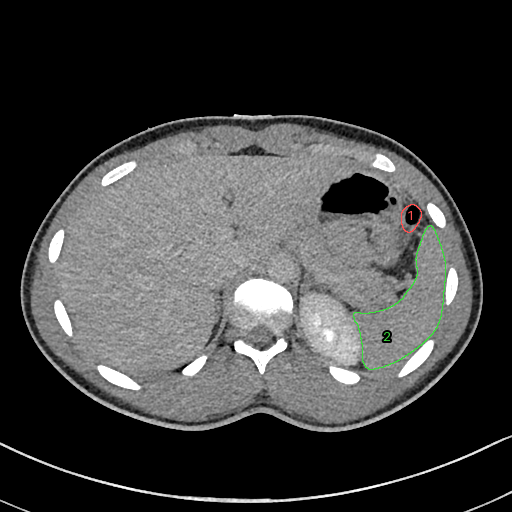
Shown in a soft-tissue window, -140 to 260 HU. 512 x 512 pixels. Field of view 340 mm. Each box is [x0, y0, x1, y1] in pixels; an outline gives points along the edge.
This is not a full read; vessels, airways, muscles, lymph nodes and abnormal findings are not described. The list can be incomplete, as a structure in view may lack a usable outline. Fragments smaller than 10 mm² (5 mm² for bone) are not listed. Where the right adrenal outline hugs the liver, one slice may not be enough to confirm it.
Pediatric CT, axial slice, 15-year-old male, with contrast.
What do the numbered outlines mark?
1: large intestine
2: spleen
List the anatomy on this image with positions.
- Spinal canal: outline 259,327 266,328 270,331 272,335 271,342 266,346 255,345 251,343 249,340 250,333 254,329
- Liver: outline 206,155 299,157 355,163 340,171 256,262 214,291 211,331 192,359 166,371 145,375 118,370 100,361 86,347 62,297 58,265 70,226 83,207 124,178 165,162
- Spleen: outline 429,225 435,230 445,260 443,303 437,327 421,345 401,359 383,367 368,369 362,361 360,333 353,313 382,310 403,297 416,277 416,253
- Stomach: outline 351,169 366,169 385,177 397,195 400,214 398,253 394,263 388,267 378,264 374,258 370,228 339,226 321,232 305,217 326,187 342,172
- Pancreas: outline 306,225 319,233 325,240 329,252 340,262 351,268 372,270 379,274 394,292 396,300 380,309 365,311 353,307 320,282 305,265 297,246 299,234
- Small intestine: outline 338,228 362,228 366,231 367,243 372,256 372,263 369,266 355,267 348,265 332,253 325,234
- Large intestine: outline 410,204 414,204 420,209 421,217 415,228 412,231 407,232 403,229 401,224 401,212 406,206
- Right adrenal gland: [215, 292, 220, 322]
- Left adrenal gland: [301, 274, 311, 293]
- Left kidney: outline 308,292 319,292 333,298 354,323 360,347 359,358 355,363 344,364 332,361 317,353 309,344 302,328 299,313 300,301
- Bones: outline 59,230 63,230 63,241 59,255 55,261 51,262 48,257 48,249 52,238; outline 57,300 59,300 63,305 69,318 72,330 72,334 70,336 64,331 55,315 54,303; outline 99,365 104,365 124,374 134,381 139,386 139,388 136,390 124,388 108,381 99,372 97,368; outline 128,162 135,163 135,166 131,171 107,185 102,185 102,178 108,172; outline 202,355 204,355 206,359 200,369 193,375 185,375 182,372 183,370; outline 259,278 272,281 286,289 292,299 292,307 290,312 279,309 275,313 271,313 269,315 266,313 260,313 257,315 242,304 234,301 235,291 241,284 250,279; outline 281,338 286,343 285,348 282,351 275,354 267,362 263,373 259,372 256,364 248,355 236,351 234,347 234,342 240,340 254,349 259,351 265,351 274,345; outline 330,366 339,367 351,371 357,374 359,379 352,384 345,384 338,381 330,373; outline 377,154 381,154 389,159 395,168 394,170 390,172 375,167 372,164 375,161; outline 428,340 433,341 433,347 429,355 415,369 403,376 399,376 398,374 407,361; outline 429,203 432,203 436,206 443,214 445,218 445,225 443,227 437,225 430,216 427,210 427,205; outline 450,268 453,268 455,270 458,283 453,299 447,304 445,298 445,286 447,275
- Skin surface: outline 238,114 318,116 383,134 419,158 443,184 457,206 471,236 481,271 483,297 479,319 466,347 448,370 423,394 394,413 343,431 305,429 263,413 199,431 173,429 130,417 92,399 63,376 34,341 26,325 20,299 24,263 43,219 74,177 103,151 153,126 183,118 232,117